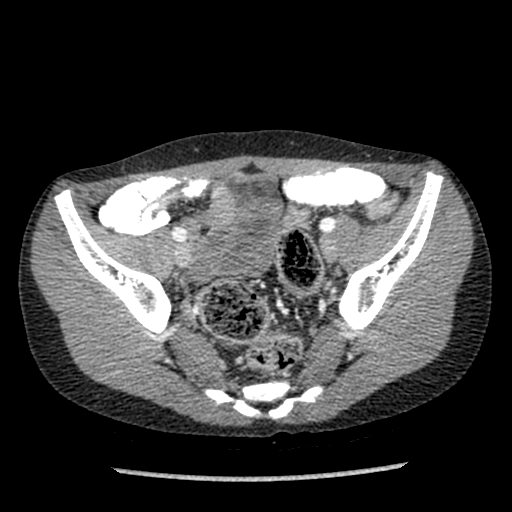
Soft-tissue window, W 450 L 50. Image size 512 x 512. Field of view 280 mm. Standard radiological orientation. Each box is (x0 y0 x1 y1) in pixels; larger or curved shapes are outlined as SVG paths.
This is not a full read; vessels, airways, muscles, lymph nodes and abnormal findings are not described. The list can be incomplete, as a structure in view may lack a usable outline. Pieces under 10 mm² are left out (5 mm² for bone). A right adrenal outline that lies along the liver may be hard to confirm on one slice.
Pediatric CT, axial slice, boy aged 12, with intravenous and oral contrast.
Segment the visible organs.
The small intestine is at outline M164 175L199 178L206 180L209 186L198 196L172 201L167 206L168 222L151 233L131 236L112 231L100 223L98 210L113 192L137 180Z; outline M237 170L244 174L270 173L275 176L282 212L272 260L260 275L217 274L206 282L193 281L189 277V235L181 221L206 211L211 204L212 182Z; outline M339 166H352L376 174L385 182L386 189L364 202L315 206L292 201L282 188L283 181L288 178L314 174Z; 46.7 cm². The large intestine is at outline M229 277L244 282L264 298L270 330L287 332L301 342V357L284 373L252 369L244 359L249 348L247 345L220 341L200 323L197 304L201 291L211 282Z; outline M289 204L309 207L311 213L307 226L324 266V278L320 288L307 296L297 295L287 290L281 284L276 268L275 244L282 230L284 212Z; outline M393 191H397L400 195V200L396 208L384 217L372 221L369 220L365 210L366 203L376 197Z; 29.4 cm². Urinary bladder: outline M253 211H260L271 216L273 219V227L270 235L263 243L257 247L248 249L241 247L236 243L235 232L238 222L241 218Z; 3.4 cm². Bones: outline M68 189L77 214L98 245L116 261L152 275L160 283L171 307L167 323L162 328L153 331L144 327L124 303L79 260L54 198Z; (206 389 233 403); (234 400 259 416); outline M270 382H285L289 387L281 396L271 400L249 399L245 397L242 390L244 387L256 384H266Z; outline M315 386L320 387L321 392L316 396L314 401L305 402L296 400L293 402L291 409L284 416L281 417L274 418L269 414L271 410H274L279 407L285 400L289 398H299L307 390Z; outline M428 172L441 176L442 180L424 244L412 264L394 283L374 318L362 329L354 330L347 325L339 310L340 298L351 274L378 260L397 243L413 216Z. Skin surface at outline M270 129L312 132L425 154L445 164L457 176L475 205L491 260L489 321L479 352L467 372L443 394L393 417L336 431L266 438L163 433L97 415L61 395L42 375L30 352L18 295V264L24 230L46 187L67 172L119 160L179 138L213 132Z.